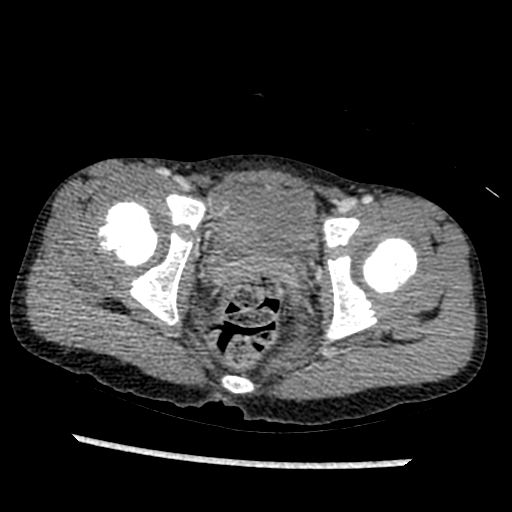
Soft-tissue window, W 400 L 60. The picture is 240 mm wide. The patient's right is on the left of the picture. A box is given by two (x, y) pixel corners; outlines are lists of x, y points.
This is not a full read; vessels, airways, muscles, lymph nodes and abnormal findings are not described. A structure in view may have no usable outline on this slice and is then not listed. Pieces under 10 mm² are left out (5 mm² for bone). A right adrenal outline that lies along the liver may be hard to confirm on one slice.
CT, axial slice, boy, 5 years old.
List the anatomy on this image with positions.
[{"structure": "right femoral head", "location": ["outline (126, 202) (137, 204) (146, 212) (149, 224) (156, 235) (155, 246) (151, 254) (138, 264) (123, 263) (107, 257) (101, 252) (97, 243) (98, 232) (108, 211) (116, 204)"]},
{"structure": "rectum", "location": ["outline (240, 283) (275, 286) (282, 291) (287, 306) (286, 330) (281, 343) (260, 365) (243, 372) (217, 364) (208, 352) (203, 336) (206, 314) (215, 294) (229, 284)"]},
{"structure": "urinary bladder", "location": ["outline (253, 171) (279, 172) (307, 186) (313, 197) (317, 222) (315, 241) (307, 252) (292, 257) (251, 255) (230, 259) (218, 251) (210, 231) (212, 196) (229, 179)"]},
{"structure": "left femoral head", "location": ["(363, 237)-(416, 292)"]},
{"structure": "other bones", "location": ["outline (174, 232) (181, 239) (186, 242) (190, 241) (192, 244) (178, 281) (175, 300) (178, 319) (173, 324) (169, 324) (139, 302) (130, 293) (130, 290) (133, 287) (131, 284) (135, 279) (166, 259) (171, 243) (170, 236)", "(166, 194)-(205, 229)", "(222, 376)-(253, 392)", "(324, 218)-(359, 247)", "outline (346, 255) (350, 259) (350, 279) (365, 294) (365, 298) (371, 304) (369, 308) (373, 310) (373, 316) (376, 321) (363, 329) (331, 339) (327, 334) (334, 316) (334, 293) (332, 291) (328, 260) (335, 260)"]},
{"structure": "skin surface", "location": ["outline (234, 154) (291, 158) (353, 180) (408, 190) (447, 212) (463, 229) (475, 250) (485, 290) (487, 343) (481, 365) (471, 380) (458, 390) (436, 399) (399, 406) (367, 417) (323, 425) (292, 426) (255, 421) (222, 405) (180, 407) (116, 391) (44, 361) (21, 344) (10, 318) (14, 283) (38, 214) (66, 178) (86, 166) (111, 158) (199, 160)"]}]